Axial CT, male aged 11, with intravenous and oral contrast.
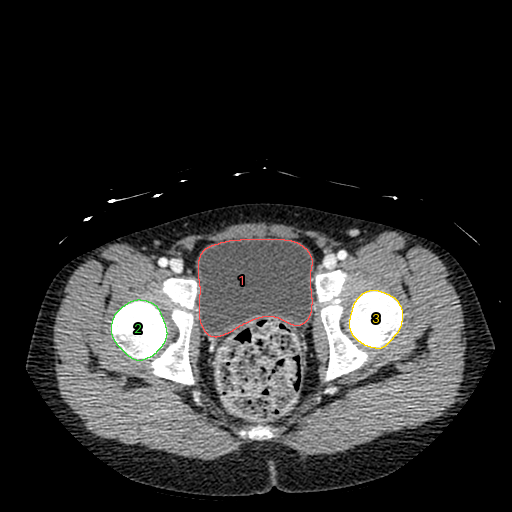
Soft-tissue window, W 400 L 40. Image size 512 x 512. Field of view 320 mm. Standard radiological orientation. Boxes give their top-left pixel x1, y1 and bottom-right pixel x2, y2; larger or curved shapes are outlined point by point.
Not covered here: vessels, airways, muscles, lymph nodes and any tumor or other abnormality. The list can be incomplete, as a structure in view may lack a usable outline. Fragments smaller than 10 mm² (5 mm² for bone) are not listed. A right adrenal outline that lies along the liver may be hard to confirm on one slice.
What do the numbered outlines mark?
1: urinary bladder
2: right femoral head
3: left femoral head
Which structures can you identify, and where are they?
Urinary bladder at outline [240, 239, 291, 240, 307, 249, 312, 259, 312, 304, 304, 323, 293, 325, 277, 317, 263, 316, 220, 336, 210, 336, 204, 331, 199, 319, 200, 254, 211, 245]. The rectum is at outline [266, 318, 279, 320, 299, 333, 305, 359, 301, 388, 292, 409, 282, 417, 255, 422, 232, 414, 223, 405, 216, 386, 215, 360, 225, 339, 248, 324]. Right femoral head: outline [137, 299, 146, 300, 157, 306, 167, 332, 164, 343, 156, 353, 142, 360, 136, 360, 128, 356, 116, 344, 111, 334, 111, 323, 114, 314, 128, 302]. Left femoral head at x1=349 y1=290 x2=402 y2=348. The other bones are at outline [175, 309, 191, 314, 193, 317, 188, 343, 188, 359, 193, 379, 193, 383, 190, 384, 158, 376, 153, 372, 154, 369, 151, 366, 151, 363, 170, 345, 174, 344, 180, 336, 179, 328, 172, 319, 172, 314]; x1=163 y1=278 x2=196 y2=308; x1=248 y1=427 x2=271 y2=437; x1=316 y1=270 x2=345 y2=302; outline [337, 298, 340, 300, 338, 305, 342, 308, 338, 321, 340, 331, 359, 350, 365, 352, 367, 357, 359, 367, 331, 379, 326, 379, 330, 360, 330, 348, 326, 330, 321, 319, 321, 311, 323, 308, 332, 305, 332, 302]. The outer skin contour is at outline [255, 203, 303, 206, 368, 220, 421, 236, 443, 248, 463, 269, 481, 306, 492, 341, 487, 363, 463, 404, 439, 433, 404, 463, 372, 481, 331, 491, 269, 491, 240, 497, 191, 495, 136, 481, 79, 440, 55, 413, 30, 375, 28, 350, 44, 296, 53, 279, 69, 262, 107, 242, 197, 212].